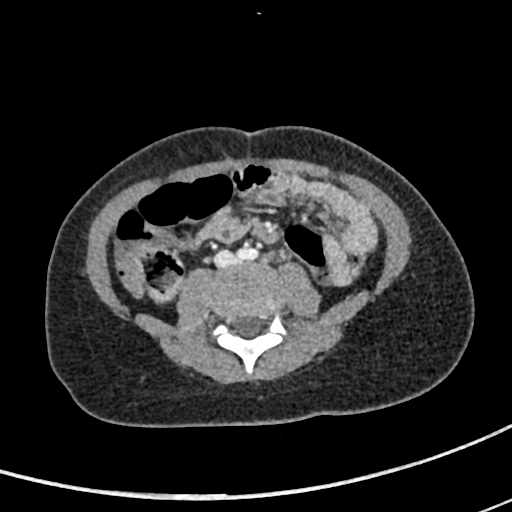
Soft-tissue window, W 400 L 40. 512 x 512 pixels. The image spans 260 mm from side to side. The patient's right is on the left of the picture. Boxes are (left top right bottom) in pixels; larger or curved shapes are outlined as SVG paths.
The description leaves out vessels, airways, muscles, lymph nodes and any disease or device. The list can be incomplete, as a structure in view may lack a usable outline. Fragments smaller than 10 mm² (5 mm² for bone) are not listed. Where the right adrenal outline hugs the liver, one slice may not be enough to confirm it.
CT, axial slice, 4 y, female, with contrast.
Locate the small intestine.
Outline M228 206H231L233 215L242 222H245L254 217L259 220L252 225L248 232L231 243H224L216 238L211 237L206 239L197 248L194 245L193 240L197 231L215 215Z; outline M250 163L284 170L305 181L332 184L348 192L364 206L375 224L377 241L375 250L369 254L360 275L354 281L346 285L331 283L323 241L325 233L339 244L349 221L337 214L327 200L310 193L298 194L284 189L282 194L287 201L284 206L256 202L257 194L272 188L273 181L240 197L230 172Z.
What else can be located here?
Large intestine: outline M217 173L225 174L231 180L233 194L229 202L202 221L181 223L171 228L175 236L171 252L184 266V279L178 293L164 303H157L149 297H135L120 279L114 263L112 234L118 219L135 202L163 184Z; outline M291 223L308 228L321 236L322 247L327 260V268L330 277L326 285H322L317 282L312 277L308 266L294 255L284 244L283 235Z
Bones: outline M276 317L278 318L285 332L276 333L281 337V341L264 350L255 359L251 372H248L246 370V365L243 359L236 352L219 344L217 339L221 334L214 333V331L219 326H223L227 332L233 336L244 340H253L259 336L269 333L270 327Z
Skin surface: outline M281 125L318 128L354 142L399 172L429 203L456 243L473 290V327L461 358L441 382L424 394L385 409L357 415L316 417L271 426L183 429L125 427L91 416L74 401L56 376L46 347L44 309L48 263L68 212L108 170L160 138L202 126L258 129Z